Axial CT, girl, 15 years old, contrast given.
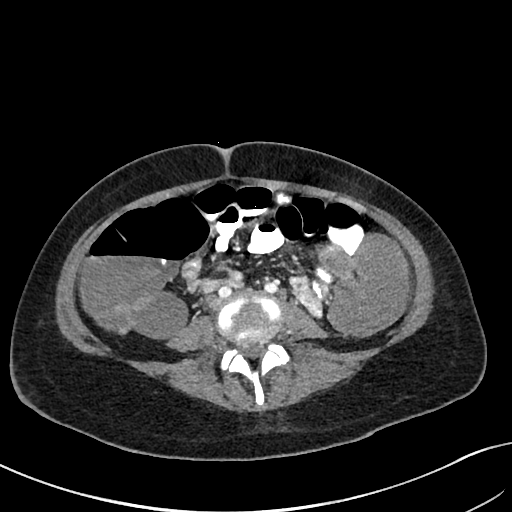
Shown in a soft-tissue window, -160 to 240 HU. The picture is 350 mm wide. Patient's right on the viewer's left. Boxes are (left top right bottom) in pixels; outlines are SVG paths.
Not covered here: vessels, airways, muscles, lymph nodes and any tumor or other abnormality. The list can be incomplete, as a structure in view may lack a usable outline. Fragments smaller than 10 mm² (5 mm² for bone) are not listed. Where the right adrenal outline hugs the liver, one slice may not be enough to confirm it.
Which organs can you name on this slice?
Small intestine and large intestine.
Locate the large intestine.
Outline M173 194L188 198L210 225L205 242L180 263L178 273L163 288L186 305V325L163 340L132 330L125 335H113L91 320L82 308L77 288L82 258L97 235L118 214Z; outline M368 232L385 234L400 246L409 268L408 300L404 313L393 323L375 333L355 336L335 329L326 313L334 294V284L353 274L356 265L354 253Z.
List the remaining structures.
Small intestine: outline M206 243L209 245V248L202 259V268L197 275L204 278H222L225 277L232 269L237 270L240 271L243 275V284L240 287L237 288L231 286H220L206 295L194 294L188 291L186 281L182 273L183 264L187 259L198 253Z; outline M219 183L235 187L263 185L338 200L362 214V236L352 253V272L348 277L331 282L322 301L321 317L314 315L293 296L288 275L311 279L317 263L316 249L329 239H304L298 244H284L266 254H256L245 250L253 231L245 228L231 237L224 252L217 251L214 246L216 231L191 197L197 190Z
Skeleton: outline M238 299H243L244 301L240 305L238 310L230 317L231 324L229 327L223 329L218 323L220 312L224 306Z; outline M228 350H235L246 361L249 370L252 373H257L263 392V402L261 404H259L256 401L254 383L251 379L239 371L231 372L226 368H222V358Z; (238 332 249 338); outline M259 298L270 299L277 305L279 309V315L277 318L270 319L268 313L263 309L261 303L256 301Z; outline M271 344L280 345L287 354L288 360L284 364L272 367L263 374L261 365L262 359L268 350V346Z
Outer skin contour: outline M246 142L291 144L345 160L400 190L435 221L459 257L485 337V370L477 386L452 403L390 425L363 439L310 453L253 461H195L133 453L56 423L26 405L16 393L10 375L12 327L30 271L45 242L70 207L105 176L147 154L186 144L232 146Z